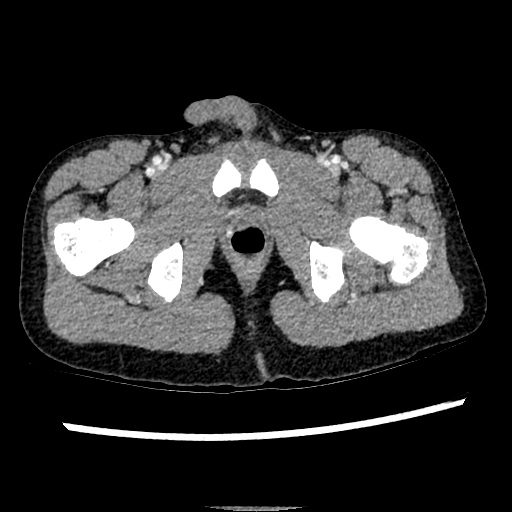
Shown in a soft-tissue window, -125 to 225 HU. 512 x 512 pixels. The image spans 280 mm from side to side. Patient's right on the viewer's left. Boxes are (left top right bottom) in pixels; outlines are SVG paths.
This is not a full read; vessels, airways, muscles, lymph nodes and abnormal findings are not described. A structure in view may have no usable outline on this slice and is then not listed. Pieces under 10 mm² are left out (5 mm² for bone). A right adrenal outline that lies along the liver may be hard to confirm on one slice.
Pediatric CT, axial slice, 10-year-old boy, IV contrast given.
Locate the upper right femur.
Outline M86 217L97 220L124 218L132 224L135 238L127 248L107 257L86 275L76 276L68 271L55 252L54 229L63 222Z; area 10.4 cm².
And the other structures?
Rectum: outline M246 225L259 226L263 228L268 234V243L265 253L261 260L257 264L252 266H244L240 264L233 256L228 242V234L232 229Z; area 4.1 cm²
Prostate gland: outline M244 204L255 205L259 209L261 217L252 223H237L234 217V210L236 207Z; area 1.4 cm²
Upper left femur: outline M361 215L375 216L425 238L429 247L428 262L418 276L409 283H397L391 278L394 268L391 262L378 261L355 246L349 235V227L352 221Z; area 10.0 cm²
Remaining bones: outline M175 243H178L182 249V282L178 293L170 301H166L162 296L153 290L147 281L151 271L153 259L160 252Z; outline M226 160H228L239 172L241 178L240 184L238 186L233 187L220 196H217L213 192L212 183L222 164Z; outline M261 159L265 160L274 173L277 180L278 191L273 196H270L261 190L250 186L249 179L252 171Z; outline M314 241L324 247L337 248L343 253L341 265L344 281L325 302L314 293L311 286L309 247Z
Body surface (skin): outline M222 96L256 102L311 130H383L422 147L437 163L449 184L481 273L485 311L478 327L465 337L372 371L323 381H282L252 387H181L132 381L75 369L40 351L29 338L21 320L19 286L24 215L32 188L44 167L64 149L90 138L170 132L182 123L192 104Z